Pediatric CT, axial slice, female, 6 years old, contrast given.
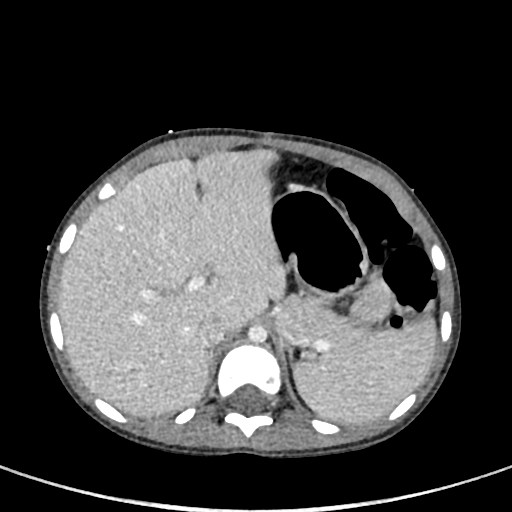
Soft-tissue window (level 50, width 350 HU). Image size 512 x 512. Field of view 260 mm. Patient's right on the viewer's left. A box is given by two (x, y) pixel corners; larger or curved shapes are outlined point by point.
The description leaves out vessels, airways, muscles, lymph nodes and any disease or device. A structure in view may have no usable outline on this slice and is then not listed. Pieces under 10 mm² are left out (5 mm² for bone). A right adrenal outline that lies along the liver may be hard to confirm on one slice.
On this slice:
Spinal canal at (232, 384)-(265, 414). Liver at outline (255, 149) (271, 150) (278, 156) (268, 170) (270, 188) (266, 220) (273, 250) (285, 276) (282, 296) (271, 299) (259, 314) (242, 326) (226, 332) (210, 350) (206, 387) (195, 402) (161, 415) (139, 417) (103, 401) (75, 371) (66, 349) (61, 319) (60, 275) (84, 224) (100, 206) (155, 166) (180, 159) (194, 164) (211, 153); 110.2 cm². The spleen is at outline (429, 317) (434, 321) (436, 330) (429, 369) (417, 386) (384, 414) (365, 422) (339, 423) (318, 414) (300, 395) (293, 376) (296, 362) (349, 350) (385, 332) (401, 330); 24.0 cm². The stomach is at outline (298, 189) (315, 190) (328, 197) (353, 228) (363, 248) (365, 277) (340, 299) (328, 301) (311, 293) (292, 269) (283, 267) (276, 251) (269, 226) (270, 208) (282, 194); 19.9 cm². The pancreas is at outline (288, 297) (310, 300) (360, 326) (372, 329) (376, 333) (358, 344) (340, 350) (332, 349) (324, 339) (318, 339) (311, 343) (291, 341) (277, 323) (281, 313) (280, 303); 8.0 cm². Small intestine: (349, 278)-(393, 325); 3.7 cm². Large intestine at outline (335, 165) (353, 170) (380, 187) (414, 228) (429, 255) (438, 283) (437, 297) (430, 314) (399, 328) (390, 326) (395, 303) (380, 269) (372, 265) (355, 227) (325, 188) (326, 172); 21.0 cm². Left adrenal gland: (286, 344)-(293, 367). Bones at (50, 315)-(62, 346); (60, 226)-(75, 251); (96, 400)-(123, 421); (100, 185)-(113, 198); (177, 409)-(193, 423); (218, 346)-(279, 395); outline (229, 414) (240, 414) (245, 417) (267, 416) (271, 421) (267, 425) (261, 425) (257, 427) (249, 435) (247, 435) (239, 427) (227, 421) (226, 417); (313, 420)-(336, 433); (391, 396)-(414, 418); (432, 247)-(444, 269); (442, 313)-(451, 339). The skin surface is at outline (210, 127) (297, 134) (363, 152) (388, 166) (411, 188) (445, 238) (459, 285) (461, 322) (457, 347) (434, 396) (409, 424) (389, 439) (363, 449) (312, 457) (209, 457) (170, 453) (116, 435) (84, 411) (60, 380) (46, 349) (40, 323) (42, 271) (59, 223) (72, 203) (95, 179) (140, 144) (167, 132).